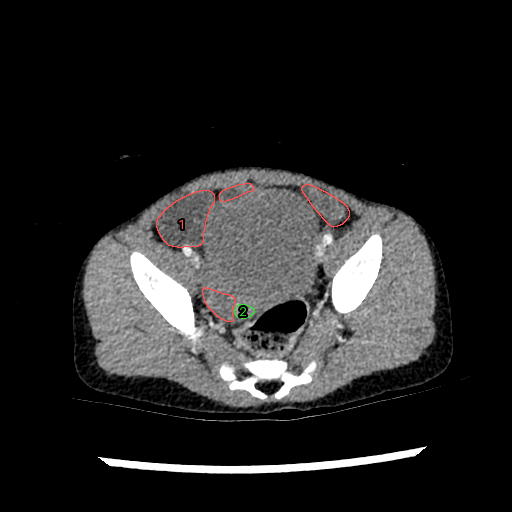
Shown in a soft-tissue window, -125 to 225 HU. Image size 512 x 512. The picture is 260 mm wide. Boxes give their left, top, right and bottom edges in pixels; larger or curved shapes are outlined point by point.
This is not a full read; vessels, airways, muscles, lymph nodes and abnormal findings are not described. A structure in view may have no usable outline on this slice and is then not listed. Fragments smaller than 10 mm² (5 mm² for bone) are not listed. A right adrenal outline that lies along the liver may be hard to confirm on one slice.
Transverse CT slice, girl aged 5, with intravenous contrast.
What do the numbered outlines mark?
1: small bowel
2: uterus with cervix
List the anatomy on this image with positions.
The small bowel is at outline (200, 190) (209, 190) (214, 194) (214, 202) (209, 209) (205, 222) (202, 243) (198, 246) (183, 247) (168, 245) (157, 230) (157, 218) (176, 200); outline (204, 287) (225, 294) (229, 294) (235, 298) (232, 309) (232, 321) (226, 321) (221, 319) (207, 306) (202, 294) (202, 289); outline (244, 183) (250, 183) (254, 189) (252, 191) (248, 191) (226, 201) (221, 201) (219, 199) (219, 193) (222, 190); outline (305, 184) (315, 186) (343, 202) (349, 210) (348, 218) (340, 225) (333, 227) (329, 225) (315, 210) (302, 192) (301, 187). Bladder at outline (270, 188) (297, 194) (306, 201) (317, 219) (319, 234) (313, 247) (316, 268) (311, 283) (304, 291) (279, 298) (261, 298) (215, 288) (205, 261) (205, 235) (213, 207) (217, 203) (231, 202) (251, 192). Rectum at outline (239, 324) (257, 324) (286, 331) (293, 338) (292, 349) (288, 354) (275, 358) (266, 358) (253, 355) (247, 352) (240, 345) (232, 332) (233, 327). Uterus with cervix: left=234, top=304, right=254, bottom=318. Large bowel: outline (293, 296) (301, 296) (304, 298) (309, 308) (307, 322) (301, 333) (296, 335) (280, 327) (253, 322) (255, 316) (263, 308). Bone at outline (134, 252) (142, 254) (160, 271) (186, 289) (190, 296) (194, 315) (193, 326) (195, 329) (192, 333) (186, 334) (173, 326) (143, 294) (133, 276) (131, 268) (130, 257); outline (257, 360) (282, 361) (286, 364) (284, 371) (294, 376) (301, 375) (313, 362) (315, 366) (308, 373) (311, 378) (310, 381) (293, 386) (280, 398) (277, 398) (275, 394) (284, 384) (281, 375) (272, 378) (257, 378) (253, 386) (265, 395) (264, 398) (260, 398) (252, 395) (245, 389) (231, 389) (229, 386) (233, 381) (224, 379) (220, 374) (220, 369) (222, 366) (225, 366) (232, 370) (234, 379) (238, 382) (242, 382) (249, 378) (256, 378) (257, 376) (245, 365); outline (375, 234) (381, 239) (382, 250) (377, 276) (357, 307) (349, 312) (340, 312) (336, 309) (332, 301) (332, 281) (334, 276) (346, 261). The body surface (skin) is at outline (237, 166) (281, 168) (320, 178) (397, 208) (425, 230) (441, 261) (451, 312) (452, 351) (440, 374) (415, 387) (345, 405) (258, 415) (198, 413) (161, 407) (104, 394) (83, 381) (74, 362) (72, 305) (78, 273) (91, 249) (111, 229) (176, 186) (206, 172).